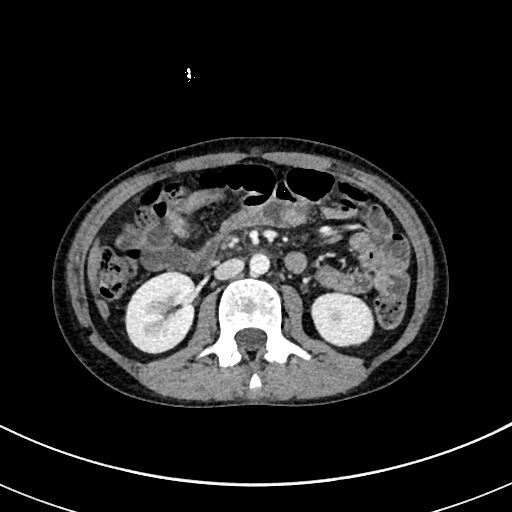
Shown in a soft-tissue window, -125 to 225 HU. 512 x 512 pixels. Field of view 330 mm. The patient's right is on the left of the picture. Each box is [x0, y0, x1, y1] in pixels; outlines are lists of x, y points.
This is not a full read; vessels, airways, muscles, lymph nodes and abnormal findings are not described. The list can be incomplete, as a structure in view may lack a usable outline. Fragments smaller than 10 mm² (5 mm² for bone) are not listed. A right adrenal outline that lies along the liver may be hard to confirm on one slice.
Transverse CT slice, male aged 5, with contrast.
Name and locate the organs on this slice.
[{"structure": "liver", "location": ["[88, 239, 98, 291]"]},
{"structure": "small bowel", "location": ["outline 233,163 266,164 280,178 292,167 319,169 363,190 373,203 384,210 393,229 407,239 408,292 391,295 374,287 364,293 343,292 318,281 314,274 323,264 344,273 362,272 358,253 349,241 352,235 369,233 371,229 356,216 327,218 317,204 311,207 309,220 303,224 293,227 258,224 234,230 218,242 211,265 201,272 174,267 153,271 143,265 139,247 133,245 120,249 116,246 115,241 121,233 144,231 158,221 159,215 150,206 139,202 141,194 149,187 160,182 163,200 175,208 197,189 201,172", "[284, 251, 306, 274]"]},
{"structure": "large bowel", "location": ["[96, 246, 140, 300]", "[96, 300, 109, 318]", "[123, 223, 133, 230]", "[134, 207, 157, 229]", "[163, 182, 188, 205]", "[373, 296, 406, 329]"]},
{"structure": "right kidney", "location": ["outline 167,272 178,272 193,282 194,287 188,298 193,307 193,319 187,333 174,346 159,352 143,351 131,341 127,332 128,304 142,284"]},
{"structure": "left kidney", "location": ["outline 330,293 342,293 353,296 368,307 373,326 366,340 354,345 336,345 327,341 319,333 312,316 312,304 318,297"]},
{"structure": "bone", "location": ["outline 248,279 266,283 274,289 280,304 281,334 304,351 309,356 308,359 290,353 281,363 268,360 265,357 268,351 267,334 263,329 251,326 239,329 234,334 236,350 241,357 233,365 220,365 219,357 213,351 201,355 220,337 219,308 224,291 231,283", "[250, 374, 260, 388]"]},
{"structure": "body surface (skin)", "location": ["outline 233,136 284,136 342,148 386,172 424,208 437,230 445,254 449,281 447,307 432,345 400,378 363,395 318,405 178,407 138,399 110,387 71,350 54,311 52,273 62,236 78,210 105,184 139,162 168,150"]}]